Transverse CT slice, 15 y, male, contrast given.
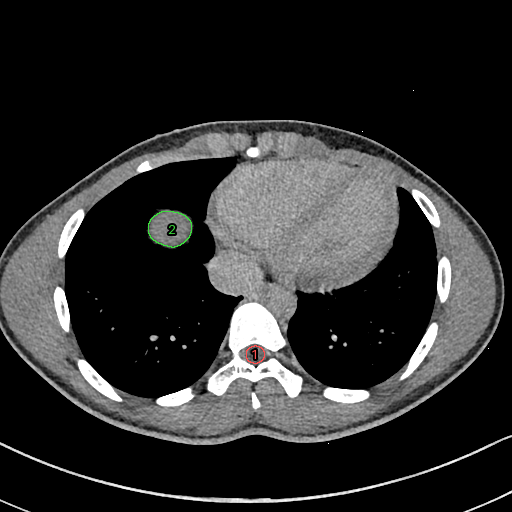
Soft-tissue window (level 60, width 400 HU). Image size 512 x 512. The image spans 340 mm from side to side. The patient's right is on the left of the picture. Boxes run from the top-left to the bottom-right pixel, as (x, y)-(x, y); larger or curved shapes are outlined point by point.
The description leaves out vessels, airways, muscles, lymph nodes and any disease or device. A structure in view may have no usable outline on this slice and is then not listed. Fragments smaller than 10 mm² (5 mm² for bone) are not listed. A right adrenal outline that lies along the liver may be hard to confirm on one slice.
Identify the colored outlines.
1: vertebral canal
2: liver
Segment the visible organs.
| Organ or tissue | Where |
|---|---|
| Vertebral canal | (246, 345)-(264, 363) |
| Right lung | outline (210, 158) (231, 160) (231, 166) (209, 193) (202, 221) (213, 248) (211, 256) (202, 265) (209, 283) (231, 298) (229, 322) (209, 366) (192, 383) (157, 397) (135, 395) (105, 379) (82, 352) (66, 298) (66, 254) (86, 215) (126, 181) (174, 162) with a hole (156, 207) (181, 209) (194, 219) (194, 234) (187, 246) (175, 251) (166, 250) (145, 237) (145, 224) with a hole (153, 333) (159, 337) (151, 342) (149, 336) |
| Left lung | outline (400, 189) (415, 201) (433, 235) (437, 275) (429, 320) (409, 358) (382, 381) (354, 388) (329, 385) (304, 368) (290, 344) (288, 326) (298, 308) (298, 294) (332, 296) (335, 290) (365, 278) (383, 261) (394, 246) (400, 228) with a hole (333, 332) (338, 337) (336, 342) (329, 337) |
| Heart | outline (284, 160) (324, 160) (353, 166) (383, 179) (395, 192) (398, 220) (391, 243) (377, 263) (359, 278) (328, 290) (303, 289) (246, 267) (225, 249) (212, 221) (211, 201) (215, 190) (237, 168) |
| Esophagus | (256, 281)-(273, 298) |
| Liver | (148, 211)-(191, 247) |
| Bone | (53, 287)-(69, 331); outline (80, 209) (83, 211) (83, 218) (73, 235) (65, 253) (60, 257) (58, 255) (58, 243) (62, 230) (71, 216); outline (79, 360) (84, 360) (89, 364) (110, 385) (121, 400) (113, 400) (92, 386) (82, 375) (78, 366); (137, 161)-(151, 171); (157, 388)-(193, 406); outline (251, 302) (261, 305) (273, 316) (285, 343) (275, 351) (258, 343) (251, 343) (242, 348) (238, 355) (255, 368) (273, 358) (299, 376) (301, 388) (295, 397) (290, 397) (279, 381) (272, 376) (256, 381) (238, 377) (231, 381) (221, 395) (216, 395) (208, 389) (209, 379) (234, 358) (229, 346) (233, 315) (240, 306); (247, 148)-(258, 157); (251, 393)-(260, 408); (324, 388)-(368, 403); outline (433, 323) (437, 325) (437, 333) (431, 347) (417, 367) (409, 375) (401, 379) (401, 376) (407, 369) (412, 355) (428, 328); outline (413, 190) (421, 192) (433, 204) (439, 217) (440, 222) (438, 226) (435, 226) (430, 222) (414, 198) (412, 194); (437, 257)-(451, 301) |
| Body surface (skin) | outline (220, 120) (300, 120) (347, 130) (392, 150) (446, 190) (488, 237) (503, 277) (503, 306) (499, 321) (476, 358) (448, 384) (398, 417) (346, 437) (317, 443) (285, 441) (263, 435) (204, 446) (159, 439) (122, 429) (95, 417) (38, 374) (1, 335) (1, 250) (40, 209) (124, 150) (171, 130) |